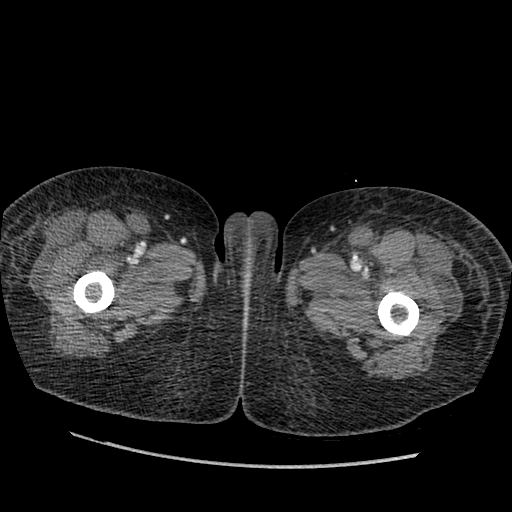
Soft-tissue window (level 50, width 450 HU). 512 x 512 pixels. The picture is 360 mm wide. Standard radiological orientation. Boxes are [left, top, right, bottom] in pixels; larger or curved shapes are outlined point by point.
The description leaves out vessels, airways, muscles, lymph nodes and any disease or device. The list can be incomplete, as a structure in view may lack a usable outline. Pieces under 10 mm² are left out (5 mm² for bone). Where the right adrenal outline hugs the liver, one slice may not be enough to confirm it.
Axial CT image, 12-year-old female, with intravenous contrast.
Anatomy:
Right proximal femur: [73, 271, 113, 312]
Left proximal femur: [378, 292, 418, 335]
Skin surface: outline 94,166 135,168 177,180 202,196 221,218 236,213 264,212 284,223 318,198 368,186 420,190 457,204 494,235 511,259 510,295 495,344 479,379 462,397 396,429 333,437 273,431 255,424 241,413 219,422 200,424 133,419 95,411 45,392 34,382 24,363 1,296 1,217 17,198 41,182 64,172